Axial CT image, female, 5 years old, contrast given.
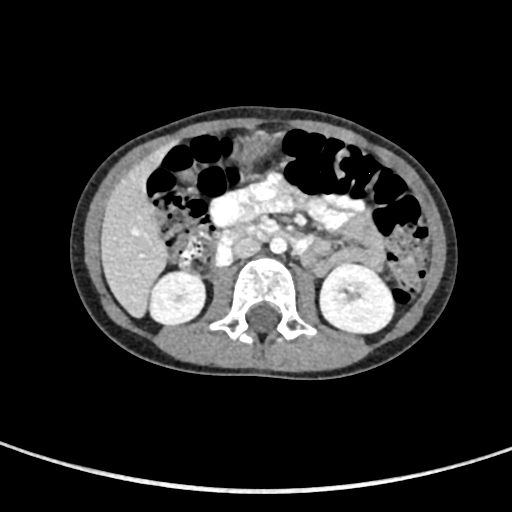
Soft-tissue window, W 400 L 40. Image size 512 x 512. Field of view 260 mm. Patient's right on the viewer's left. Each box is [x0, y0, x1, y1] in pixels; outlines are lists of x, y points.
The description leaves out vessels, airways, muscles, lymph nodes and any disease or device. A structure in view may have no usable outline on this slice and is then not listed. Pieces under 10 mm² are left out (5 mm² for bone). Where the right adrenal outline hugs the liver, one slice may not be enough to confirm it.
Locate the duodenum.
Outline 248,227 256,227 264,232 286,232 294,236 297,241 295,245 292,245 279,235 274,235 266,241 261,241 250,235 240,235 233,241 231,245 234,258 231,264 228,266 217,267 214,261 214,257 217,239 220,232 224,229 241,229; area 3.1 cm².
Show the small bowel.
Outline 271,172 279,174 289,186 309,198 337,196 364,202 384,245 381,270 375,271 358,261 349,261 319,277 305,267 295,247 307,234 328,242 333,253 348,247 367,248 357,240 343,239 339,232 330,233 302,210 265,212 227,227 215,224 211,214 214,200 232,190 263,181; area 19.4 cm².
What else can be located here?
- Liver: outline 173,140 144,180 145,197 166,252 166,262 149,288 145,313 136,317 117,300 104,275 101,260 104,214 112,192 124,175 146,156; area 17.9 cm²
- Gallbladder: [179, 171, 193, 182]
- Stomach: outline 256,133 268,133 275,136 277,138 276,148 269,155 253,163 243,164 238,162 233,155 234,145 236,141 242,136; area 2.8 cm²
- Pancreas: [235, 223, 249, 227]
- Large bowel: outline 204,133 232,139 232,151 223,164 237,167 241,172 238,183 221,195 206,199 217,231 213,273 205,278 183,271 169,260 146,188 147,177 173,146 with a hole 185,169 192,170 195,175 194,180 186,184 177,178 177,174; outline 293,127 352,142 387,164 408,184 429,227 427,277 412,301 400,304 394,298 392,288 396,280 386,263 385,242 374,225 369,199 329,194 309,196 284,179 281,172 289,158 281,152 280,138; area 49.2 cm²
- Right kidney: outline 175,272 189,273 200,279 204,287 203,305 191,319 181,323 162,323 155,320 150,314 150,294 153,287 162,277; area 6.1 cm²
- Left kidney: outline 348,264 360,265 372,271 391,293 392,315 389,321 376,331 358,333 339,329 322,313 320,291 326,278 337,267; area 10.4 cm²
- Bone: outline 261,258 275,260 289,272 297,315 316,331 314,334 301,333 287,339 277,329 282,319 280,308 264,298 253,303 244,314 247,328 242,333 250,337 251,342 241,341 238,336 234,339 224,329 210,328 211,324 230,312 235,286 242,269 248,263
- Body surface (skin): outline 234,106 298,108 344,118 399,146 431,176 453,221 457,245 455,279 436,321 405,351 371,369 329,379 207,375 179,371 142,359 109,338 91,318 72,275 70,234 76,206 93,173 111,153 137,136 194,114